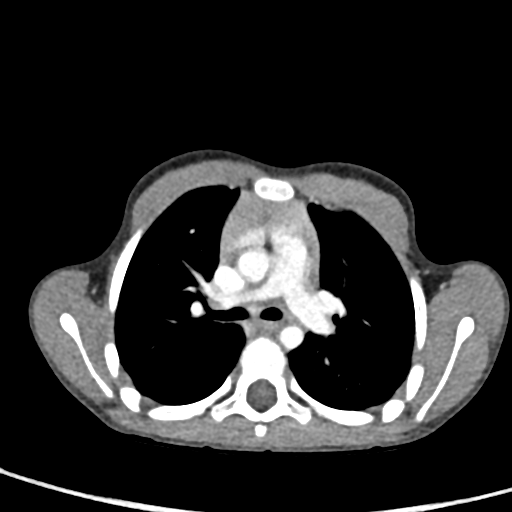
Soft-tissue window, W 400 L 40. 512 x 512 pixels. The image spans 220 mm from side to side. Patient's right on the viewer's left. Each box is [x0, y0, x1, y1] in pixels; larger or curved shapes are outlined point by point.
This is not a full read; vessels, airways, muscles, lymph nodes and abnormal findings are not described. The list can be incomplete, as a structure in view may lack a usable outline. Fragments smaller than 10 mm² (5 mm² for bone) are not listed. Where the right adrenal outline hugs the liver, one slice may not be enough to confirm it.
Transverse CT slice, male, 5 years old, contrast given.
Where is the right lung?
Outline 213,186 236,193 219,229 217,263 207,279 181,257 179,262 195,283 180,291 199,296 189,304 188,318 209,316 210,322 234,324 243,335 243,344 221,384 208,395 188,403 163,403 143,393 120,360 116,344 116,313 120,295 132,257 152,225 185,194.
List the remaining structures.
Thymus: outline 246,192 251,192 264,201 279,204 300,200 313,226 317,239 317,248 302,231 295,227 266,223 244,228 223,249 221,247 222,234 228,218
Vertebral canal: [248, 382, 275, 409]
Esophagus: [250, 324, 273, 336]
Left lung: outline 313,204 331,212 351,212 367,223 391,250 411,294 413,345 407,373 386,400 362,409 340,409 319,401 301,387 290,367 288,355 308,333 327,339 336,333 335,318 340,319 347,314 342,299 320,285 320,241 309,212
Bone: outline 64,313 69,314 75,321 78,329 79,338 85,354 94,371 111,391 111,396 108,396 100,387 95,378 91,374 76,341 62,327 60,323 60,317; [104, 343, 118, 376]; outline 138,231 140,231 139,238 127,264 119,289 117,301 112,311 109,306 109,293 113,273 122,252; [120, 387, 140, 411]; outline 228,377 230,379 229,389 216,398 201,413 185,419 177,420 156,419 149,414 151,410 162,406 181,406 203,400 220,388; outline 259,338 266,338 279,347 284,359 281,376 285,382 287,394 292,400 309,410 310,418 304,424 290,415 280,415 269,421 250,420 240,413 231,413 219,421 212,416 212,409 235,392 243,372 241,361 243,353 249,344 with a hole 262,377 268,379 276,387 278,400 271,408 260,414 248,405 245,396 249,384; [255, 178, 293, 200]; [256, 426, 265, 435]; outline 292,378 309,397 320,404 337,410 363,412 369,414 372,417 372,419 366,423 359,425 347,425 326,417 319,413 308,401 291,388 290,386; [382, 399, 403, 422]; [406, 365, 423, 399]; [411, 279, 426, 348]; outline 464,317 469,317 472,319 474,325 473,330 460,344 444,384 426,410 423,417 418,420 416,418 418,412 433,395 446,370 455,345 457,327
Body surface (skin): outline 206,149 230,151 277,165 344,162 371,169 390,179 407,196 417,239 426,254 441,262 478,262 497,273 510,288 510,329 490,372 472,398 437,429 409,445 347,455 317,456 238,455 171,448 113,430 76,399 54,374 34,338 29,316 34,290 53,271 95,256 111,241 132,190 145,174 170,158